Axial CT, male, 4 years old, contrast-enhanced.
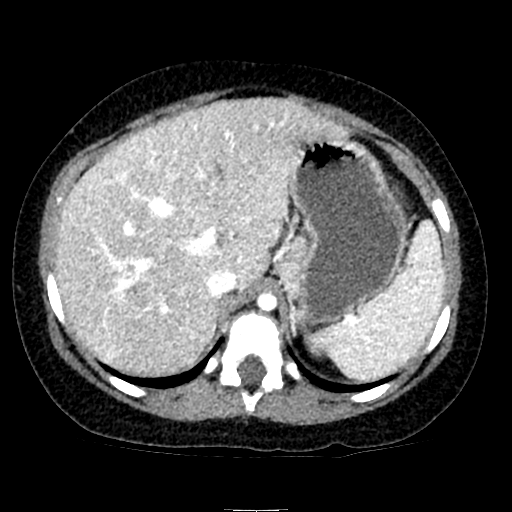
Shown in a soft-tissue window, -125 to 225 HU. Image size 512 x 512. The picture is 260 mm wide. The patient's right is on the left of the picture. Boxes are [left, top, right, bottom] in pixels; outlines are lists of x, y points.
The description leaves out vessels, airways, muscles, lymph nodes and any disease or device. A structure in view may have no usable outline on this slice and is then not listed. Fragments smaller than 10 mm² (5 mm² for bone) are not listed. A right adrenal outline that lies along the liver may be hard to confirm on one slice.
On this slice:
[{"structure": "liver", "location": ["outline 266,97 291,100 342,127 349,136 345,139 304,140 296,145 288,178 287,208 269,250 269,265 256,279 238,288 235,286 236,276 229,268 220,267 211,274 207,286 217,298 217,308 203,347 191,362 170,372 137,373 106,361 78,335 60,290 57,234 70,192 108,152 153,126 216,102"]},
{"structure": "right lung", "location": ["outline 201,363 203,365 197,374 190,379 169,387 154,387 151,385 136,382 134,380 145,381 155,380 158,378 170,378 173,376 181,376 189,372"]},
{"structure": "right adrenal gland", "location": ["[206, 323, 215, 344]"]},
{"structure": "spinal canal", "location": ["outline 247,358 255,358 259,360 263,366 263,376 256,383 246,383 241,379 238,374 238,367 240,363"]},
{"structure": "pancreas", "location": ["outline 298,236 301,236 305,239 306,250 300,263 298,294 296,297 290,297 287,294 286,288 276,268 277,265 286,255 293,240"]},
{"structure": "left adrenal gland", "location": ["[288, 299, 305, 337]"]},
{"structure": "stomach", "location": ["outline 312,140 349,141 366,148 381,167 406,219 405,241 391,281 339,319 313,326 304,320 300,312 301,269 311,240 290,191 298,146"]},
{"structure": "left kidney", "location": ["[304, 332, 322, 355]"]},
{"structure": "left lung", "location": ["[311, 377, 356, 391]"]},
{"structure": "spleen", "location": ["outline 423,220 430,220 435,227 444,265 444,290 437,316 419,347 402,365 379,377 352,379 336,365 315,333 334,324 358,321 358,308 388,288 404,268 406,255"]},
{"structure": "large intestine", "location": ["outline 393,178 397,178 405,183 407,192 415,204 414,207 411,209 407,209 394,192 391,185 391,181"]},
{"structure": "skeleton", "location": ["outline 49,275 53,276 58,289 58,293 60,295 60,301 63,312 62,321 56,315 49,301 47,289 47,280", "[110, 377, 143, 396]", "[205, 358, 217, 372]", "outline 251,313 271,320 278,332 278,349 282,360 280,367 282,386 280,388 272,388 266,391 262,386 267,367 262,358 254,353 245,355 236,366 240,378 239,385 227,385 221,382 222,356 230,339 230,329 238,318", "[242, 392, 261, 411]", "[286, 363, 298, 378]", "[352, 384, 389, 401]", "outline 446,306 449,308 449,319 447,327 438,342 429,350 427,349 427,347 429,345 436,322", "[432, 199, 449, 231]"]},
{"structure": "outer skin contour", "location": ["outline 217,58 316,66 384,92 411,111 429,130 469,198 481,232 487,269 487,308 481,346 473,369 458,395 432,422 407,439 374,450 333,447 309,452 175,449 133,444 96,435 78,425 52,400 30,364 16,321 12,258 20,208 39,167 70,128 120,86 169,65"]}]